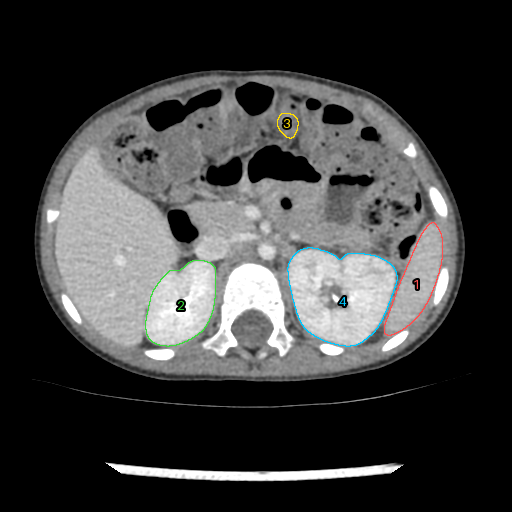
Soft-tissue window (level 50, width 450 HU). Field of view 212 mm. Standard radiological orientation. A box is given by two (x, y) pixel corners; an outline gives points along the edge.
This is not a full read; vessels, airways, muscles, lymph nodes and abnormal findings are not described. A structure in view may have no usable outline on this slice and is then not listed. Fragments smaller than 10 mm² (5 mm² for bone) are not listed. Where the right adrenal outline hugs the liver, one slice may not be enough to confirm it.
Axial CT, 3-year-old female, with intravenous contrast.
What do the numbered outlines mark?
1: spleen
2: right kidney
3: stomach
4: left kidney
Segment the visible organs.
[{"structure": "liver", "location": ["outline (92, 145) (101, 167) (112, 179) (146, 199) (159, 211) (180, 251) (178, 260) (164, 270) (151, 287) (145, 305) (141, 340) (132, 345) (107, 338) (86, 319) (72, 300) (57, 262) (55, 234) (64, 189) (77, 163)"]},
{"structure": "large intestine", "location": ["outline (245, 79) (269, 84) (278, 93) (271, 128) (260, 142) (212, 161) (197, 176) (153, 197) (118, 181) (102, 164) (96, 144) (116, 121) (167, 96) (182, 97) (201, 88) (233, 85)", "outline (286, 90) (332, 100) (356, 111) (383, 134) (413, 171) (423, 192) (426, 213) (401, 271) (391, 260) (374, 250) (372, 234) (358, 220) (358, 204) (378, 184) (378, 179) (363, 172) (329, 171) (318, 166) (300, 145) (298, 115) (283, 109)"]},
{"structure": "right kidney", "location": ["outline (192, 260) (204, 260) (215, 267) (215, 298) (209, 321) (201, 332) (187, 341) (169, 346) (156, 344) (148, 338) (145, 329) (152, 291) (169, 270) (179, 270)"]},
{"structure": "duodenum", "location": ["(166, 205)-(201, 255)"]},
{"structure": "small intestine", "location": ["outline (271, 140) (281, 140) (295, 147) (323, 172) (364, 174) (375, 179) (373, 186) (355, 203) (357, 224) (371, 238) (370, 251) (289, 243) (272, 228) (270, 220) (254, 203) (200, 195) (182, 203) (170, 201) (168, 192) (171, 189) (198, 179) (208, 165) (236, 154) (246, 155)"]},
{"structure": "pancreas", "location": ["(190, 200)-(255, 237)"]},
{"structure": "spinal canal", "location": ["(231, 309)-(273, 347)"]},
{"structure": "stomach", "location": ["(277, 113)-(298, 138)"]},
{"structure": "left kidney", "location": ["outline (307, 247) (327, 251) (339, 259) (347, 253) (375, 255) (394, 267) (397, 280) (387, 309) (375, 331) (362, 342) (350, 346) (330, 343) (314, 336) (301, 324) (292, 299) (287, 267) (292, 256)"]},
{"structure": "spleen", "location": ["outline (431, 222) (436, 224) (442, 237) (442, 259) (435, 285) (419, 315) (402, 330) (387, 335) (384, 333) (384, 324) (396, 290) (421, 233)"]},
{"structure": "bones", "location": ["(62, 294)-(81, 323)", "(145, 349)-(174, 360)", "outline (245, 263) (266, 268) (280, 292) (284, 308) (284, 327) (292, 338) (290, 346) (283, 355) (280, 355) (279, 350) (267, 342) (274, 328) (270, 318) (254, 307) (244, 309) (235, 316) (230, 325) (230, 331) (237, 344) (230, 346) (223, 355) (203, 345) (220, 328) (223, 295) (231, 274)", "(320, 343)-(343, 355)", "(382, 330)-(408, 351)", "(404, 143)-(415, 157)", "(429, 187)-(447, 216)", "(433, 268)-(448, 304)"]},
{"structure": "skin surface", "location": ["outline (210, 71) (243, 74) (296, 72) (353, 86) (386, 103) (427, 147) (459, 211) (464, 236) (464, 262) (459, 287) (449, 311) (434, 332) (414, 350) (376, 369) (326, 379) (171, 381) (140, 375) (103, 359) (82, 344) (59, 319) (42, 288) (34, 251) (37, 207) (57, 155) (88, 118) (111, 102) (169, 78)"]}]